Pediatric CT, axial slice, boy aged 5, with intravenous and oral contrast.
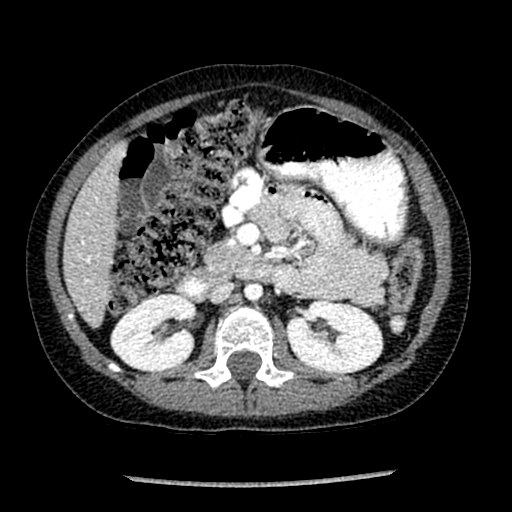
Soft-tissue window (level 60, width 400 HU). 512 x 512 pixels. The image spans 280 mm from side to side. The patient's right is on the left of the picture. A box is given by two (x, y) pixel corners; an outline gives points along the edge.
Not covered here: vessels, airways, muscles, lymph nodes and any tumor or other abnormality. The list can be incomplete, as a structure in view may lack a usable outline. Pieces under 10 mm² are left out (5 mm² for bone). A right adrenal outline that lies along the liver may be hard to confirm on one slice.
Outlined structures:
Liver: outline (124, 138) (127, 147) (117, 171) (114, 246) (104, 312) (94, 329) (80, 314) (68, 293) (63, 270) (64, 240) (70, 211) (82, 185) (103, 156)
Large intestine: outline (233, 100) (245, 101) (255, 112) (257, 138) (249, 159) (229, 181) (209, 240) (193, 264) (171, 287) (138, 299) (117, 316) (110, 315) (107, 306) (118, 244) (173, 181) (178, 170) (177, 143) (180, 135) (199, 118) (222, 111); outline (411, 237) (417, 237) (422, 245) (422, 272) (409, 310) (405, 314) (396, 314) (389, 309) (388, 305) (388, 278) (396, 252) (400, 246)
Right kidney: outline (164, 294) (181, 296) (194, 304) (195, 316) (181, 324) (182, 330) (187, 328) (191, 332) (193, 347) (188, 357) (178, 365) (158, 371) (141, 370) (126, 363) (114, 351) (110, 342) (112, 331) (135, 305) (152, 296)
Small intestine: outline (193, 107) (199, 109) (199, 114) (179, 132) (175, 140) (176, 169) (172, 178) (137, 221) (125, 232) (120, 232) (119, 178) (132, 140) (147, 126) (164, 116); outline (249, 165) (269, 181) (302, 183) (319, 191) (329, 200) (355, 239) (386, 258) (388, 273) (382, 284) (385, 302) (381, 306) (367, 308) (347, 299) (296, 295) (294, 292) (301, 278) (298, 265) (315, 249) (302, 229) (292, 230) (284, 242) (273, 243) (251, 219) (234, 228) (225, 227) (223, 207) (228, 201) (230, 187) (238, 172)
Duodenum: outline (251, 261) (277, 262) (292, 266) (299, 274) (296, 286) (283, 290) (262, 281) (232, 276) (214, 287) (202, 299) (193, 299) (179, 290) (184, 278) (195, 270) (217, 266) (231, 266)
Pancreas: outline (221, 241) (231, 241) (240, 244) (247, 249) (250, 257) (246, 260) (231, 264) (209, 265) (205, 263) (203, 259) (205, 251) (213, 244)
Spinal canal: outline (242, 350) (255, 353) (259, 357) (261, 362) (257, 371) (249, 377) (236, 376) (230, 371) (228, 367) (228, 360) (230, 356) (235, 352)
Stomach: outline (300, 105) (324, 108) (355, 121) (378, 133) (393, 147) (408, 186) (407, 224) (398, 243) (380, 246) (364, 241) (321, 187) (304, 179) (278, 179) (260, 165) (258, 151) (267, 125) (281, 111)
Left kidney: outline (322, 300) (349, 304) (371, 317) (383, 339) (381, 352) (374, 362) (363, 369) (336, 373) (314, 368) (295, 355) (288, 340) (288, 323) (294, 317) (309, 318) (310, 304)
Bones: (108, 364)-(119, 371); outline (240, 308) (255, 310) (265, 318) (273, 334) (271, 338) (273, 365) (279, 371) (293, 374) (277, 386) (269, 385) (256, 377) (262, 364) (261, 356) (256, 351) (246, 348) (234, 350) (228, 356) (226, 367) (230, 373) (229, 379) (212, 387) (204, 379) (195, 376) (196, 372) (208, 370) (215, 364) (217, 333) (220, 325)
Skin surface: outline (211, 64) (290, 64) (320, 70) (351, 82) (404, 118) (425, 142) (445, 174) (461, 208) (469, 238) (471, 273) (467, 311) (457, 344) (443, 371) (417, 401) (399, 413) (357, 426) (303, 433) (177, 432) (124, 423) (100, 415) (67, 387) (48, 360) (35, 328) (26, 286) (28, 230) (42, 192) (71, 150) (114, 107) (164, 78)